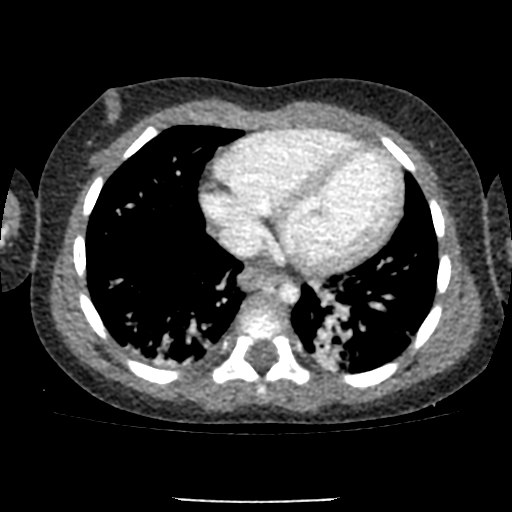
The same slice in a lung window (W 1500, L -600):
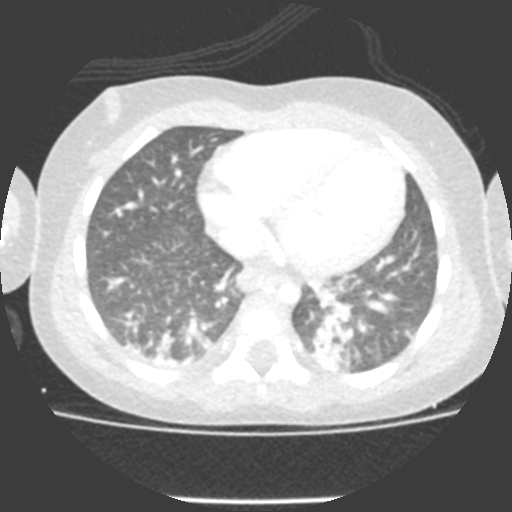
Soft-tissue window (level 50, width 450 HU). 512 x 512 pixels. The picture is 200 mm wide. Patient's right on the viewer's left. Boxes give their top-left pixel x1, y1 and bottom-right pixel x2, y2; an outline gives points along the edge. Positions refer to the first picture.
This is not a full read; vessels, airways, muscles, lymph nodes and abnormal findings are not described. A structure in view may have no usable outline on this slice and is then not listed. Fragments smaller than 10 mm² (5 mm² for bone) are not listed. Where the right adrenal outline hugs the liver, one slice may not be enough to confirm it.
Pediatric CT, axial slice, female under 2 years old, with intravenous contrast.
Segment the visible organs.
Right lung at outline [174, 126, 212, 126, 242, 132, 235, 139, 219, 145, 205, 163, 196, 197, 205, 233, 242, 265, 235, 276, 235, 285, 243, 298, 229, 325, 215, 341, 203, 335, 207, 325, 193, 316, 184, 330, 183, 340, 187, 345, 195, 340, 200, 350, 182, 358, 170, 354, 173, 340, 167, 333, 162, 336, 155, 352, 148, 355, 130, 343, 120, 343, 105, 325, 92, 300, 86, 267, 88, 222, 102, 188, 125, 161]. Right nipple area at x1=104 y1=88 x2=121 y2=123. Heart at outline [294, 128, 329, 130, 369, 140, 388, 151, 397, 160, 401, 171, 403, 207, 387, 240, 360, 263, 330, 275, 292, 275, 240, 259, 208, 233, 206, 217, 200, 206, 202, 176, 219, 148, 251, 132]. The vertebral canal is at outline [259, 340, 266, 340, 270, 342, 275, 348, 275, 359, 267, 369, 257, 369, 252, 366, 247, 359, 248, 349, 253, 343]. The esophagus is at x1=248 y1=268 x2=281 y2=284. Left lung at outline [407, 175, 421, 191, 435, 236, 437, 269, 431, 304, 416, 328, 403, 331, 408, 341, 396, 355, 370, 369, 357, 371, 353, 363, 361, 360, 361, 354, 353, 343, 354, 335, 356, 332, 366, 334, 374, 327, 360, 316, 356, 318, 352, 314, 354, 305, 342, 300, 341, 296, 362, 282, 355, 270, 392, 240, 406, 214] with a hole [386, 255, 394, 255, 396, 259, 376, 272, 374, 265] with a hole [366, 289, 374, 291, 371, 299, 377, 297, 378, 291, 391, 291, 398, 299, 387, 314, 382, 314, 370, 310, 363, 303, 362, 292]. Bone at x1=74 y1=238 x2=85 y2=273; x1=80 y1=296 x2=104 y2=335; x1=84 y1=179 x2=101 y2=212; x1=126 y1=128 x2=155 y2=155; x1=130 y1=362 x2=175 y2=383; outline [257, 312, 267, 314, 278, 325, 276, 333, 287, 340, 296, 363, 308, 374, 306, 381, 298, 383, 286, 378, 271, 380, 267, 377, 268, 372, 279, 357, 278, 350, 271, 337, 256, 339, 245, 352, 244, 358, 256, 374, 253, 380, 234, 378, 217, 382, 214, 379, 215, 370, 228, 359, 238, 339, 244, 334, 243, 327, 246, 319]; x1=346 y1=364 x2=395 y2=387; x1=383 y1=139 x2=413 y2=169; x1=416 y1=308 x2=440 y2=345; x1=431 y1=202 x2=443 y2=234; x1=438 y1=257 x2=450 y2=290. Body surface (skin) at outline [177, 77, 212, 78, 250, 85, 277, 85, 322, 78, 358, 79, 404, 90, 432, 108, 461, 141, 481, 174, 510, 205, 510, 209, 506, 209, 511, 239, 510, 303, 482, 369, 452, 394, 419, 411, 332, 425, 225, 426, 161, 421, 105, 403, 69, 377, 42, 344, 25, 295, 18, 289, 1, 285, 0, 229, 5, 207, 1, 203, 17, 183, 41, 169, 62, 134, 108, 87].